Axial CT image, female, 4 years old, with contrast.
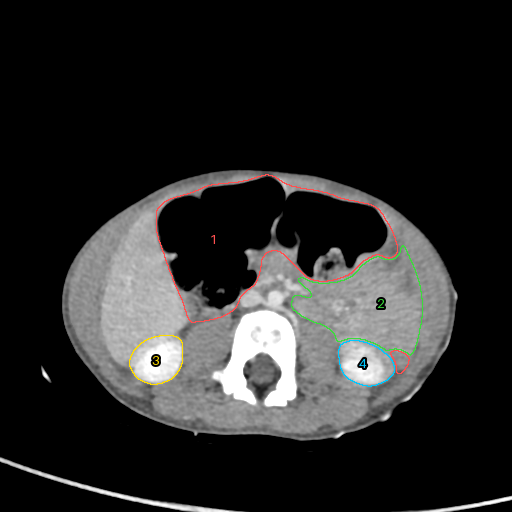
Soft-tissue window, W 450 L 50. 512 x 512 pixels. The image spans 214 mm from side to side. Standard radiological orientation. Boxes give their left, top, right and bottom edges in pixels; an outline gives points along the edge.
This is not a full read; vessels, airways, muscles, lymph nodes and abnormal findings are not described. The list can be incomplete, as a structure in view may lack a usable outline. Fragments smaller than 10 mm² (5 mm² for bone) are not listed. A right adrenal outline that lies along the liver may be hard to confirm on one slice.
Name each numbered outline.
1: large bowel
2: small bowel
3: right kidney
4: left kidney
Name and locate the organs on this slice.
[{"structure": "liver", "location": ["outline (147, 210) (154, 213) (155, 236) (183, 308) (185, 324) (176, 333) (159, 333) (142, 339) (130, 351) (124, 368) (111, 357) (104, 342) (100, 321) (102, 303) (110, 270) (124, 237) (134, 221)"], "area": "area 13.5 cm²"},
{"structure": "small bowel", "location": ["outline (402, 245) (415, 269) (422, 298) (419, 334) (410, 355) (400, 349) (385, 350) (359, 338) (337, 341) (328, 328) (293, 310) (291, 301) (294, 295) (311, 295) (298, 278) (319, 283) (343, 280) (373, 257) (394, 258)"], "area": "area 15.0 cm²"},
{"structure": "large bowel", "location": ["outline (265, 174) (292, 186) (375, 206) (393, 232) (397, 252) (389, 258) (373, 255) (348, 275) (318, 281) (306, 277) (279, 251) (269, 251) (261, 260) (255, 284) (240, 297) (232, 311) (214, 319) (191, 322) (158, 240) (156, 210) (170, 198) (207, 185) (237, 182)", "left=390, top=350, right=409, bottom=373"], "area": "area 37.9 cm²"},
{"structure": "right kidney", "location": ["left=129, top=335, right=182, bottom=384"], "area": "area 3.7 cm²"},
{"structure": "left kidney", "location": ["left=338, top=340, right=394, bottom=386"], "area": "area 3.5 cm²"},
{"structure": "bone", "location": ["outline (259, 310) (269, 310) (284, 317) (294, 331) (296, 390) (294, 398) (287, 400) (284, 406) (267, 406) (264, 403) (281, 377) (280, 367) (268, 353) (258, 352) (244, 363) (242, 369) (246, 387) (255, 398) (254, 404) (225, 393) (222, 383) (212, 376) (214, 372) (220, 372) (227, 366) (231, 358) (235, 330) (242, 317)"]},
{"structure": "body surface (skin)", "location": ["outline (246, 171) (305, 175) (351, 188) (409, 219) (431, 241) (447, 267) (455, 291) (455, 316) (443, 354) (424, 382) (414, 385) (384, 415) (363, 429) (334, 439) (312, 442) (262, 436) (206, 435) (175, 429) (134, 412) (113, 397) (87, 368) (69, 339) (62, 314) (64, 281) (75, 255) (101, 224) (134, 201) (175, 182) (205, 174)"]}]